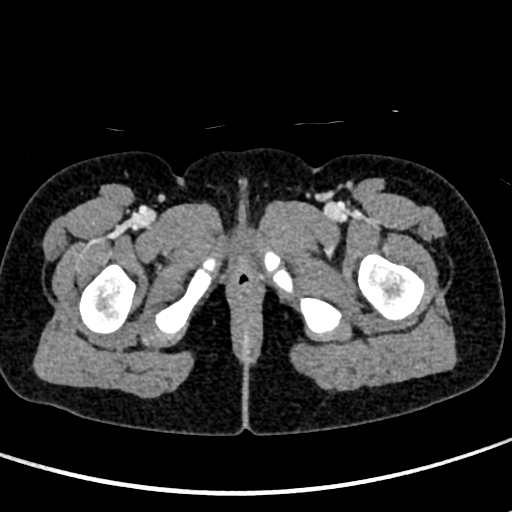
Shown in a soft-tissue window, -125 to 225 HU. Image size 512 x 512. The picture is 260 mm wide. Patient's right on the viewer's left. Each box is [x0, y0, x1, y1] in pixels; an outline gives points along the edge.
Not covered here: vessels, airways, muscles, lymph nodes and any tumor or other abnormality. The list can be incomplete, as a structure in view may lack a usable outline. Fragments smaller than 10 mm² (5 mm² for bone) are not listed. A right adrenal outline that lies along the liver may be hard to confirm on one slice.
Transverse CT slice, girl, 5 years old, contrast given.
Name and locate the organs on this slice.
Right proximal femur at outline 112,264 118,265 122,269 135,284 135,289 123,324 109,333 100,333 90,329 82,319 80,301 88,284 104,268; 7.1 cm². Left proximal femur at outline 371,254 379,255 394,264 406,267 417,275 422,282 422,291 417,304 412,311 399,319 383,315 358,284 358,273 362,260; 7.6 cm². The other bones are at outline 207,262 211,263 211,267 208,272 208,284 191,308 185,322 176,331 169,333 162,330 157,323 157,316 163,310 184,296 196,273; outline 269,254 273,254 276,256 278,260 278,269 288,276 291,282 291,285 288,288 284,288 276,282 274,271 266,265 266,257; outline 307,298 320,300 334,308 339,314 337,324 333,328 326,331 315,331 311,329 304,317 301,308 302,301. Skin surface: outline 251,148 285,150 310,162 359,153 393,156 421,164 451,183 477,216 499,271 507,327 501,354 490,374 479,385 457,397 376,423 303,435 240,435 218,439 97,423 27,401 1,382 1,248 23,207 47,179 76,162 116,152 148,152 180,167 214,152.